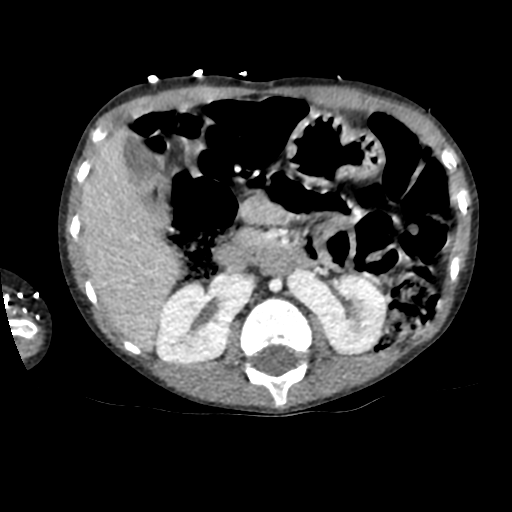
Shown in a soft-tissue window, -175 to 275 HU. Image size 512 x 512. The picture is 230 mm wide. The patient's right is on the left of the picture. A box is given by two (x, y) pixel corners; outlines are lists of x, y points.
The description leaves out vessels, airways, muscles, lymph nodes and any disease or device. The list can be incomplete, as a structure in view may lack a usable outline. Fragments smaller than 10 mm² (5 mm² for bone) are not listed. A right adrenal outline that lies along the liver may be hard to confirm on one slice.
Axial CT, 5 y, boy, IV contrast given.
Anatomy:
- Liver: outline (120, 128) (124, 129) (119, 143) (121, 166) (143, 193) (153, 225) (178, 263) (177, 274) (157, 317) (153, 346) (149, 352) (129, 339) (109, 315) (92, 281) (84, 244) (82, 199) (86, 180) (97, 154)
- Gallbladder: (121, 134)-(151, 184)
- Small intestine: outline (163, 108) (184, 108) (202, 115) (205, 122) (201, 129) (200, 145) (195, 154) (194, 165) (180, 165) (171, 172) (167, 194) (168, 223) (165, 229) (160, 231) (143, 191) (152, 174) (152, 159) (139, 137) (128, 131) (126, 125) (144, 112); outline (241, 170) (286, 171) (315, 189) (343, 194) (360, 211) (383, 210) (393, 214) (400, 220) (395, 237) (400, 256) (397, 266) (381, 277) (361, 275) (348, 269) (334, 271) (322, 264) (322, 246) (313, 232) (315, 219) (290, 225) (261, 225) (244, 221) (240, 215) (244, 192) (234, 179)
- Right and left kidneys: outline (243, 273) (254, 274) (257, 281) (231, 321) (222, 352) (204, 361) (171, 362) (162, 359) (156, 350) (156, 338) (160, 313) (170, 297) (180, 288) (195, 283) (200, 284) (205, 292) (228, 276); outline (296, 269) (307, 270) (324, 283) (341, 303) (346, 318) (354, 314) (355, 308) (351, 300) (339, 292) (341, 276) (350, 274) (362, 277) (379, 291) (385, 301) (386, 314) (379, 335) (370, 348) (348, 354) (341, 353) (332, 346) (321, 320) (295, 296) (287, 284) (289, 274)
- Large intestine: outline (269, 95) (299, 98) (311, 109) (271, 164) (259, 170) (239, 169) (229, 179) (239, 200) (239, 209) (233, 229) (214, 251) (220, 267) (218, 274) (209, 281) (178, 286) (176, 282) (181, 266) (167, 241) (172, 175) (179, 168) (195, 167) (208, 122) (205, 106) (210, 100) (256, 100); outline (376, 110) (382, 110) (402, 122) (431, 150) (445, 172) (450, 196) (445, 213) (447, 245) (431, 262) (431, 284) (439, 294) (435, 312) (420, 329) (379, 352) (372, 349) (388, 316) (388, 291) (405, 262) (397, 244) (403, 226) (397, 207) (381, 204) (361, 208) (356, 201) (358, 188) (377, 178) (385, 161) (382, 144) (367, 126) (368, 116)
- Duodenum: outline (307, 235) (314, 237) (319, 243) (319, 262) (310, 267) (298, 265) (283, 275) (269, 273) (256, 265) (236, 266) (224, 264) (216, 256) (218, 247) (230, 240) (245, 246) (260, 246) (272, 241) (293, 245)
- Pancreas: (234, 226)-(269, 244)
- Spinal canal: (254, 346)-(295, 374)
- Stomach: outline (318, 112) (334, 114) (351, 128) (365, 130) (374, 136) (382, 151) (381, 166) (374, 175) (362, 179) (344, 179) (322, 186) (302, 179) (293, 171) (287, 159) (292, 137) (309, 116)
- Bones: (11, 319)-(37, 338); (69, 215)-(80, 239); (77, 161)-(90, 182); (85, 281)-(96, 303); (92, 128)-(105, 142); (124, 341)-(139, 353); outline (271, 299) (288, 302) (306, 320) (311, 331) (311, 342) (305, 351) (297, 351) (281, 343) (269, 343) (255, 353) (247, 355) (241, 347) (240, 337) (248, 316) (256, 306); outline (303, 363) (305, 363) (306, 365) (303, 377) (299, 381) (292, 384) (287, 389) (285, 397) (286, 400) (283, 404) (280, 405) (276, 404) (274, 397) (264, 385) (253, 384) (250, 381) (246, 372) (246, 365) (248, 364) (251, 368) (269, 376) (278, 377) (292, 369) (295, 369); (442, 150)-(456, 169); (450, 257)-(459, 279); (453, 189)-(467, 214)
- Skin surface: outline (1, 276) (14, 276) (26, 282) (41, 297) (48, 310) (51, 323) (50, 338) (44, 352) (35, 359) (24, 356) (16, 343) (8, 318) (1, 305) (3, 300); outline (203, 73) (255, 82) (327, 77) (374, 84) (427, 110) (459, 148) (471, 173) (478, 204) (477, 245) (471, 277) (459, 307) (440, 335) (383, 379) (352, 394) (292, 415) (262, 416) (203, 405) (172, 393) (135, 370) (100, 340) (80, 313) (62, 269) (58, 216) (66, 174) (86, 127) (105, 104) (136, 84) (146, 80) (165, 82) (180, 75) (187, 82) (195, 82)